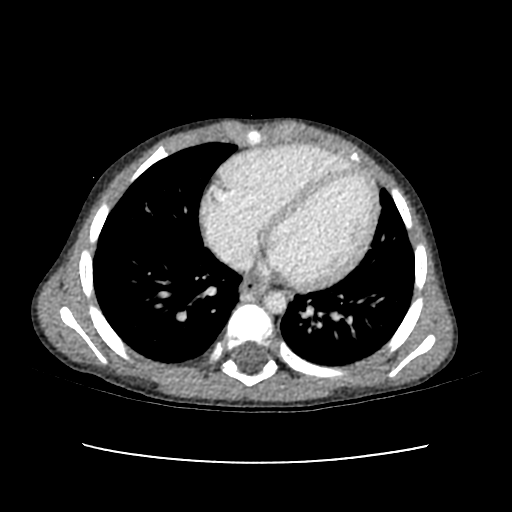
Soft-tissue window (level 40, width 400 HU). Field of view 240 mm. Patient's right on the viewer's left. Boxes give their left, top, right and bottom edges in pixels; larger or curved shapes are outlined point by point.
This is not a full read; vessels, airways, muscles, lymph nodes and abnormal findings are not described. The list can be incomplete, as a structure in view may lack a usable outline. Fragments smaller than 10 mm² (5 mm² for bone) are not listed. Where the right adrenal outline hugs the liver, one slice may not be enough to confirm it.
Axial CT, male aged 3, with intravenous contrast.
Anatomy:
| Label | Position |
|---|---|
| Vertebral canal | outline (247, 340) (254, 340) (260, 343) (265, 349) (265, 362) (263, 366) (257, 371) (244, 371) (240, 369) (234, 361) (233, 354) (235, 348) (240, 343) |
| Right lung | outline (212, 142) (232, 144) (236, 148) (205, 185) (199, 200) (197, 224) (203, 245) (240, 277) (237, 301) (215, 339) (202, 353) (182, 361) (153, 359) (124, 341) (100, 307) (94, 288) (93, 265) (98, 239) (108, 215) (141, 174) (180, 150) with a hole (210, 285) (214, 285) (218, 292) (214, 296) (202, 297) (201, 293) with a hole (181, 309) (188, 315) (184, 322) (175, 319) (175, 313) |
| Left lung | outline (383, 190) (399, 213) (413, 254) (413, 286) (409, 305) (390, 337) (372, 352) (334, 365) (307, 359) (286, 342) (280, 327) (282, 318) (296, 297) (331, 288) (360, 264) (372, 248) (382, 211) (380, 194) with a hole (308, 298) (322, 310) (351, 313) (356, 334) (353, 336) (344, 322) (336, 326) (326, 318) (321, 329) (309, 334) (305, 326) (299, 324) (298, 314) |
| Heart | outline (282, 142) (303, 142) (336, 152) (365, 168) (377, 189) (377, 220) (362, 256) (342, 277) (313, 291) (293, 290) (230, 267) (207, 247) (201, 234) (200, 204) (219, 167) (244, 149) |
| Esophagus | outline (246, 277) (255, 277) (261, 279) (266, 282) (269, 285) (269, 287) (262, 296) (243, 293) (239, 290) (239, 287) (241, 282) |
| Bone | outline (63, 307) (66, 307) (72, 313) (76, 322) (90, 339) (90, 341) (97, 350) (104, 357) (105, 362) (101, 361) (87, 342) (72, 327) (67, 325) (62, 320) (60, 316) (60, 310); outline (84, 251) (86, 251) (91, 258) (92, 268) (91, 291) (88, 296) (83, 290) (79, 274) (79, 261) (81, 254); left=89, top=205, right=108, bottom=241; outline (90, 307) (93, 307) (99, 311) (119, 338) (122, 343) (126, 358) (116, 353) (102, 339) (93, 324) (89, 312); outline (160, 146) (164, 149) (164, 151) (167, 154) (152, 163) (132, 179) (133, 175) (138, 168); left=214, top=344, right=221, bottom=357; outline (229, 360) (231, 360) (235, 364) (236, 370) (239, 373) (247, 376) (256, 376) (260, 374) (263, 371) (264, 366) (270, 360) (272, 360) (275, 363) (276, 368) (270, 376) (248, 386) (242, 381) (228, 375) (223, 371) (224, 363); outline (245, 306) (256, 306) (264, 312) (269, 318) (271, 331) (267, 336) (261, 339) (261, 342) (247, 339) (229, 347) (228, 342) (231, 339) (237, 340) (238, 338) (228, 336) (228, 324) (235, 311); left=248, top=131, right=259, bottom=143; outline (282, 343) (300, 359) (315, 366) (336, 370) (341, 373) (339, 375) (324, 377) (306, 374) (294, 369) (282, 357) (280, 353) (280, 346); outline (429, 335) (432, 335) (434, 337) (434, 342) (432, 346) (427, 351) (411, 359) (395, 375) (391, 376) (389, 374); outline (419, 298) (422, 301) (422, 307) (413, 329) (406, 339) (398, 347) (391, 350) (390, 342) (394, 334) (412, 304); left=392, top=190, right=411, bottom=227; left=415, top=245, right=427, bottom=288 |
| Body surface (skin) | outline (218, 118) (300, 118) (326, 124) (365, 142) (399, 170) (426, 214) (455, 319) (455, 349) (439, 372) (405, 389) (321, 405) (218, 407) (175, 403) (128, 391) (75, 370) (50, 352) (34, 327) (34, 295) (63, 248) (94, 185) (117, 160) (150, 138) (185, 124) |